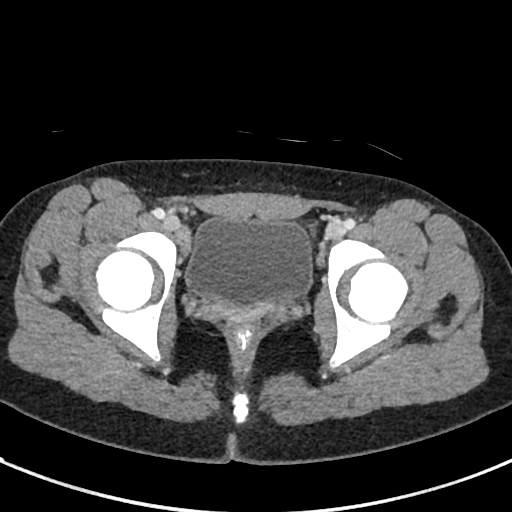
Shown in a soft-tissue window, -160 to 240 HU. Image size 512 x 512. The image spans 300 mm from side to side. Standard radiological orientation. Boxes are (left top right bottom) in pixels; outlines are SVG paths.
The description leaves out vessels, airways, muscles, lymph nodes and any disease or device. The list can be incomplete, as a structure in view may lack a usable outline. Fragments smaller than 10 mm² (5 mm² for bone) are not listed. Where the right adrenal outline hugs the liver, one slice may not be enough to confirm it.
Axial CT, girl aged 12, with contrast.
Anatomy:
- Urinary bladder: outline M219 216L300 224L307 234L312 259L311 283L307 291L291 299L271 298L254 304L226 302L192 291L186 283L185 272L196 229L202 222Z; 32.7 cm²
- Rectum: outline M235 323H254L256 325L255 339L250 353L246 359H239L236 357L230 341L229 327Z; 2.8 cm²
- Right femoral head: outline M119 251H128L140 255L149 263L153 273V282L148 299L133 309H121L112 306L101 296L97 286L96 276L99 264L108 255Z; 9.3 cm²
- Left femoral head: outline M369 263H385L393 266L401 274L407 285V291L400 307L393 317L388 320L370 321L364 319L355 313L350 306L348 295L351 280L362 266Z; 9.5 cm²
- Other bones: outline M150 231L164 235L175 246L173 276L158 319L156 343L159 359L157 360L114 331L102 317L106 308L139 310L155 305L161 300L165 279L159 264L140 249L118 247L117 245L133 235Z; outline M238 394L245 395L247 399V402L245 404L247 408V413L241 421L237 420V417L234 413V409L236 406L234 403V399Z; outline M348 239L363 242L379 250L384 256L367 259L345 269L335 289L337 302L351 317L363 322L366 320L387 324L390 330L389 334L377 343L339 365L332 366L330 360L336 348L337 323L328 285L329 256L331 249L336 244Z
- Skin surface: outline M173 158L288 162L388 176L425 190L472 219L510 258V407L447 433L360 457L304 465H206L161 459L101 445L1 405V216L33 190L92 166L120 160Z